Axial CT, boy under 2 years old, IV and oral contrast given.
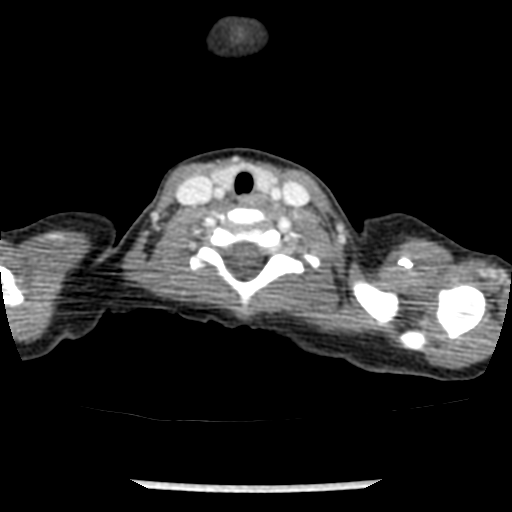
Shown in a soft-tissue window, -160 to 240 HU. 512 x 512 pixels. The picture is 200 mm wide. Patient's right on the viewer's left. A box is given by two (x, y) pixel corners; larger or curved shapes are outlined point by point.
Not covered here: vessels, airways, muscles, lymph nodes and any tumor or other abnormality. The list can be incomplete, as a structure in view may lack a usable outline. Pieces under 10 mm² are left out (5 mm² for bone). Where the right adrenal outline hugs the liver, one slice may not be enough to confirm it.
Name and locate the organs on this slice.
Spinal canal: (231, 247)-(260, 274)
Esophagus: (243, 194)-(266, 205)
Bones: (1, 266)-(23, 305); outline (203, 247) (208, 247) (214, 250) (221, 258) (225, 269) (239, 282) (248, 282) (254, 279) (271, 257) (278, 253) (282, 253) (300, 262) (303, 270) (298, 273) (290, 272) (279, 275) (257, 289) (244, 302) (238, 291) (219, 273) (218, 268) (212, 263) (201, 259) (200, 262) (202, 265) (195, 269) (191, 267) (191, 258) (195, 257); outline (216, 228) (227, 230) (234, 235) (241, 232) (250, 232) (253, 230) (259, 230) (263, 233) (270, 229) (273, 229) (279, 234) (279, 244) (273, 250) (269, 247) (261, 246) (256, 242) (247, 239) (237, 240) (225, 246) (214, 245) (210, 241) (210, 238) (213, 234) (213, 231); (227, 208)-(264, 223); (354, 283)-(397, 323); (401, 332)-(424, 348); (437, 285)-(485, 338)
Skin surface: outline (224, 148) (259, 150) (302, 166) (320, 179) (343, 208) (356, 218) (406, 214) (465, 246) (509, 262) (511, 282) (506, 304) (510, 308) (481, 370) (460, 380) (377, 373) (312, 353) (272, 333) (154, 312) (115, 314) (84, 335) (40, 355) (31, 355) (21, 349) (1, 309) (1, 305) (5, 305) (0, 282) (2, 232) (69, 211) (92, 212) (115, 222) (127, 222) (143, 209) (175, 165) (197, 154); (212, 18)-(261, 56)